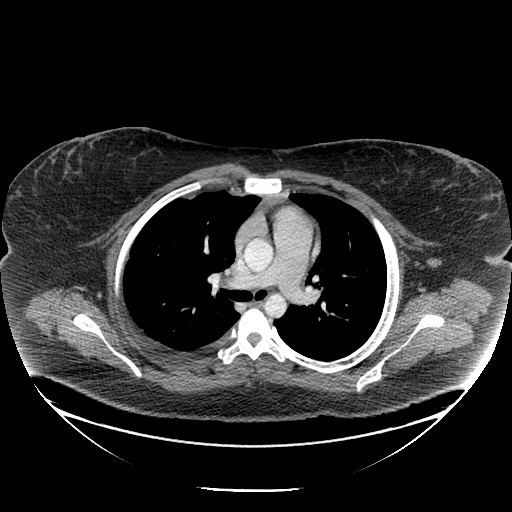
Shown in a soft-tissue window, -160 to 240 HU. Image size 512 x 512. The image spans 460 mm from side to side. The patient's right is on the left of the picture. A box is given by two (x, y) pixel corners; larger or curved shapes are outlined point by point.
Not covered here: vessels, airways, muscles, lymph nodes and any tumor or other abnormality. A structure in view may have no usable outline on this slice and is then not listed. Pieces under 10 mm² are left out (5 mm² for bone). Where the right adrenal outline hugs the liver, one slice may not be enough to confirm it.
Axial CT image, female, 15 years old, IV contrast given.
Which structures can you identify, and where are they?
Vertebral canal: (246, 331)-(260, 343). Right lung: outline (205, 192) (256, 196) (259, 199) (235, 231) (233, 261) (206, 277) (213, 298) (221, 290) (233, 290) (235, 299) (231, 300) (232, 307) (239, 316) (218, 338) (193, 349) (177, 349) (151, 337) (131, 315) (123, 288) (125, 268) (137, 236) (159, 210) (179, 198) (191, 200) with a hole (207, 234) (211, 251) (207, 256) (202, 251). Left lung at outline (294, 194) (329, 196) (351, 206) (369, 222) (384, 254) (386, 290) (380, 316) (359, 347) (336, 359) (315, 359) (299, 353) (279, 335) (275, 325) (290, 306) (311, 308) (317, 304) (325, 288) (319, 273) (310, 275) (323, 248) (321, 224) (292, 199) with a hole (349, 237) (351, 240) (351, 245) (352, 246) (349, 251) (348, 250) (348, 238) with a hole (341, 273) (355, 275) (357, 278) (355, 280) (342, 278) with a hole (323, 299) (329, 311) (349, 320) (334, 316) (327, 318) (318, 305). Heart at outline (267, 201) (285, 201) (300, 206) (311, 215) (319, 231) (318, 255) (301, 282) (288, 293) (241, 285) (232, 279) (237, 231) (255, 208). The right breast is at outline (129, 127) (151, 128) (214, 146) (227, 157) (228, 162) (195, 169) (171, 179) (101, 231) (76, 245) (33, 251) (9, 249) (3, 235) (2, 216) (11, 180) (39, 154) (59, 142). Left breast: outline (352, 139) (394, 140) (431, 146) (463, 156) (493, 172) (502, 185) (510, 222) (511, 246) (507, 254) (489, 265) (456, 260) (418, 235) (367, 192) (313, 169) (304, 161) (308, 146). Bone at outline (78, 314) (84, 314) (91, 319) (98, 326) (107, 343) (116, 352) (126, 357) (132, 362) (140, 372) (140, 375) (137, 375) (124, 360) (116, 355) (101, 337) (91, 331) (81, 329) (75, 325) (73, 320); outline (197, 183) (199, 187) (191, 189) (171, 199) (159, 208) (142, 225) (129, 244) (123, 257) (118, 275) (117, 287) (117, 262) (123, 244) (134, 225) (147, 210) (163, 197) (175, 190); outline (375, 219) (389, 234) (394, 245) (398, 262) (399, 289) (392, 323) (384, 338) (370, 354) (349, 367) (333, 372) (313, 369) (288, 357) (281, 361) (267, 351) (263, 351) (255, 359) (242, 352) (229, 363) (225, 363) (219, 357) (218, 353) (221, 350) (223, 356) (224, 352) (236, 342) (237, 338) (232, 336) (232, 331) (233, 329) (238, 332) (241, 318) (251, 309) (262, 313) (269, 326) (275, 328) (287, 346) (311, 360) (325, 363) (339, 361) (363, 346) (381, 319) (387, 296) (387, 260) with a hole (251, 332) (257, 332) (262, 337) (254, 347) (246, 339); (245, 178)-(281, 194); outline (383, 360) (384, 362) (380, 367) (380, 377) (374, 381) (365, 383) (359, 389) (357, 387) (357, 383) (360, 378); outline (427, 314) (440, 316) (444, 320) (444, 323) (439, 327) (423, 327) (411, 337) (410, 336) (414, 332) (422, 317). Body surface (skin) at outline (125, 126) (153, 128) (219, 146) (294, 148) (354, 138) (399, 140) (443, 148) (486, 167) (499, 177) (505, 191) (511, 224) (511, 288) (496, 345) (482, 372) (461, 395) (443, 395) (385, 415) (364, 419) (315, 417) (258, 423) (187, 421) (136, 415) (95, 401) (63, 385) (34, 378) (19, 353) (2, 296) (0, 258) (6, 245) (1, 221) (5, 190) (10, 180) (30, 161) (52, 146) (79, 136); outline (441, 408) (445, 408) (445, 412) (443, 415) (436, 421) (428, 423) (426, 421) (428, 417).